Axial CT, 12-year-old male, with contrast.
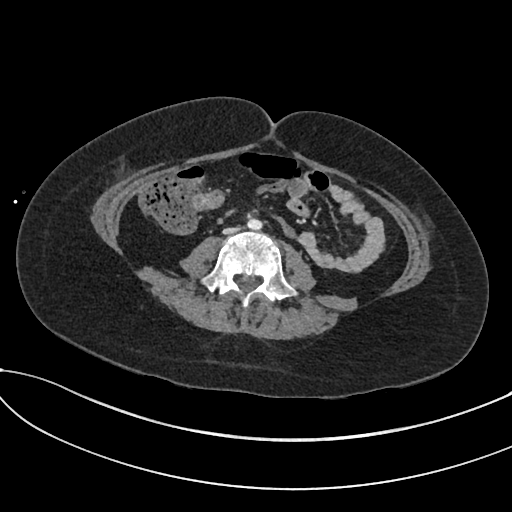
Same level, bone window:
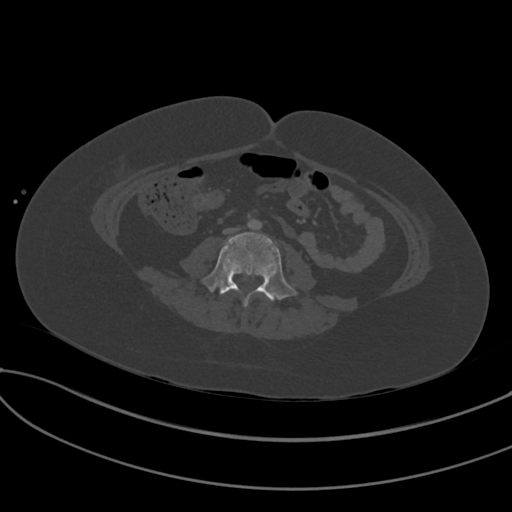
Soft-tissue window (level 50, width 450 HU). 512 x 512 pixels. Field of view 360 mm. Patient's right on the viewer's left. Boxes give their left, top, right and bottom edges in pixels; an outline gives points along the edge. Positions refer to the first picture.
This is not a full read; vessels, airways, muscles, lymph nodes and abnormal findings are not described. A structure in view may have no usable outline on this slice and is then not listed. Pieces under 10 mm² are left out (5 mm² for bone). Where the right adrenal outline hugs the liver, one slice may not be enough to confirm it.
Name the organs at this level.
Small intestine and large intestine.
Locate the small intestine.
Outline (212, 189) (218, 189) (225, 193) (225, 204) (221, 208) (216, 210) (210, 210) (201, 213) (198, 212) (194, 207) (193, 199) (198, 194) (208, 192); outline (299, 167) (325, 172) (335, 185) (357, 195) (369, 214) (381, 219) (385, 247) (369, 266) (358, 272) (326, 269) (317, 264) (299, 243) (299, 235) (309, 231) (314, 234) (315, 243) (324, 252) (344, 258) (363, 244) (366, 227) (355, 225) (345, 218) (340, 212) (339, 205) (328, 192) (312, 191) (306, 197) (310, 213) (307, 217) (297, 215) (288, 209) (286, 202) (290, 195) (287, 188).
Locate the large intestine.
Outline (191, 166) (201, 166) (207, 176) (203, 187) (191, 199) (191, 205) (198, 217) (198, 225) (193, 232) (186, 235) (171, 233) (163, 229) (153, 217) (142, 213) (138, 196) (142, 188) (150, 182); left=217, top=208, right=236, bottom=224; outline (244, 151) (282, 154) (297, 160) (297, 166) (283, 191) (271, 193) (263, 191) (259, 195) (257, 194) (256, 189) (258, 186) (261, 184) (273, 184) (276, 180) (261, 178) (243, 167) (239, 163) (239, 157); outline (269, 212) (274, 212) (287, 222) (295, 230) (297, 236) (294, 238) (286, 237) (282, 225) (272, 217).
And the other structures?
Skeleton: outline (245, 232) (265, 236) (277, 248) (281, 263) (281, 275) (294, 290) (291, 295) (270, 299) (264, 293) (256, 290) (263, 283) (263, 277) (244, 271) (236, 273) (232, 277) (237, 289) (231, 289) (224, 293) (221, 293) (217, 286) (210, 290) (202, 282) (214, 271) (220, 251) (228, 239); left=244, top=299, right=247, bottom=303
Outer skin contour: outline (214, 96) (247, 100) (275, 118) (301, 111) (325, 112) (347, 118) (388, 139) (431, 175) (469, 226) (481, 251) (489, 286) (481, 329) (467, 354) (453, 368) (406, 387) (379, 389) (341, 399) (265, 397) (240, 391) (190, 389) (113, 365) (59, 338) (41, 323) (20, 286) (16, 244) (26, 207) (43, 181) (77, 149) (124, 122) (165, 106)